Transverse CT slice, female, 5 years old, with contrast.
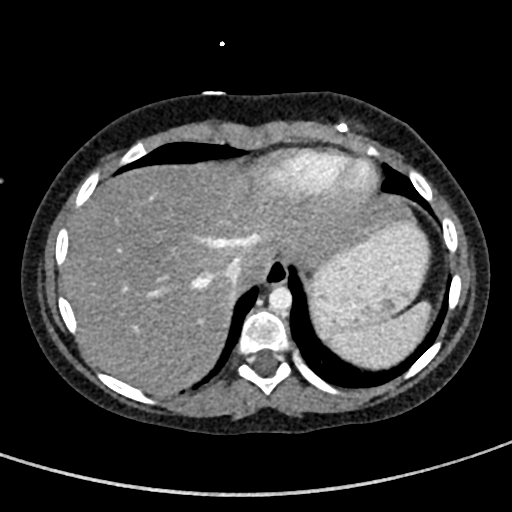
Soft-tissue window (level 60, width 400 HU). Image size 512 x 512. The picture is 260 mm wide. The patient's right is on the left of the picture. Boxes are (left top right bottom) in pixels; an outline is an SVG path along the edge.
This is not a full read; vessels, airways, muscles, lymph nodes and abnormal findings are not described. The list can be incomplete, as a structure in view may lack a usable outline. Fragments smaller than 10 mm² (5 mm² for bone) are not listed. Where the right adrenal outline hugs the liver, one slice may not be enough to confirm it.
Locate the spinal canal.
At (255 349 276 376).
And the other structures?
- Right lung: outline M177 142L228 146L239 150L240 153L238 155L210 158L195 162L155 163L139 167H130L132 163L157 148L166 144Z; outline M253 288H255L257 291L255 301L243 318L236 342L222 365L218 367V362L226 346L236 304L244 294Z; 6.4 cm²
- Left lung: (273 266 285 280); outline M291 268L295 271L301 284L309 322L316 337L341 360L359 370L375 373L399 366L416 351L435 326L431 342L395 376L383 383L363 387H345L323 379L308 365L292 337L290 312L293 298L288 284Z; outline M385 166H388L399 172L408 179L419 195L420 202L410 199L404 195L398 193H391L384 190L383 182L385 179Z; 11.5 cm²
- Heart: outline M283 148H306L369 158L377 165L379 186L367 197L330 203H296L274 197L254 184L252 174L267 153Z; 15.2 cm²
- Esophagus: (262 259 287 286); 1.4 cm²
- Liver: outline M209 161L240 163L258 191L282 202L326 206L366 200L382 193L398 196L409 207L411 215L369 231L311 269L291 252L279 250L263 268L259 281L235 299L223 344L210 369L189 386L163 395L105 373L92 359L68 295L66 274L70 233L79 211L108 180L151 166H184Z; 109.1 cm²
- Spleen: outline M423 302L427 303L431 309L425 332L413 348L395 363L380 367L363 365L341 354L331 343V338L337 332L389 322Z; 9.2 cm²
- Stomach: outline M400 220H411L419 225L430 245L428 270L418 294L391 318L367 326L339 329L325 341L316 332L312 321L308 293L310 275L370 233Z; 24.8 cm²
- Bones: (55 229 68 264); (59 298 76 331); (76 174 97 205); outline M100 374L115 378L139 390L142 395L151 400L152 403L139 401L115 391L100 379Z; (122 143 145 162); outline M283 363H286L289 367V373L280 380L268 394L265 393L257 384L242 376L239 371V368L242 365H245L260 378H272L276 374L278 368Z; (240 311 287 352); outline M295 355L302 364L336 392L331 393L325 391L309 381L299 369L294 358Z; outline M437 343H439V348L434 356L421 369L413 375L406 377V375L415 362L428 349Z; (410 172 431 199); (443 219 457 251); (449 276 460 307)
- Skin surface: outline M211 91L235 94L321 91L358 98L410 126L459 184L477 216L487 246V307L469 355L451 379L424 402L388 419L306 434L211 435L153 426L108 411L77 392L48 361L31 329L21 292L24 245L44 194L70 157L115 119L152 102Z